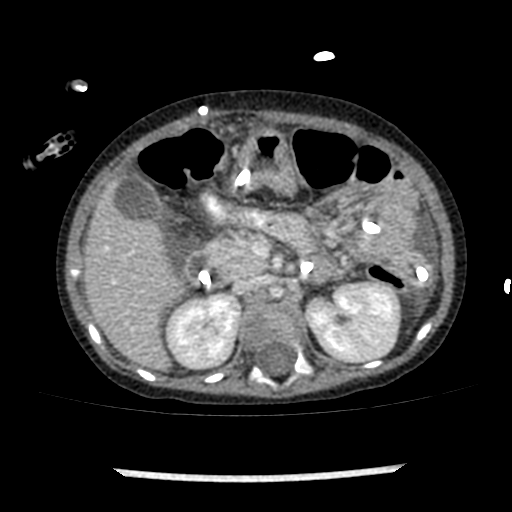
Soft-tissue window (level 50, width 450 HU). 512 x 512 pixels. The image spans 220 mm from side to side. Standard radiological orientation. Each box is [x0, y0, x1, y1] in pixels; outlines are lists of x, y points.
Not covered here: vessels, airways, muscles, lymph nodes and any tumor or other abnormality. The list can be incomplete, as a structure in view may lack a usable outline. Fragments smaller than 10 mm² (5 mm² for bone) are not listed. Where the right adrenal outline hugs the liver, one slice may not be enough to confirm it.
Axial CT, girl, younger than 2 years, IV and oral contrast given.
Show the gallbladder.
Outline 128,174 138,176 153,190 162,211 162,215 158,220 147,224 127,221 111,206 110,197 115,184.
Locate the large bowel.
Outline 195,125 211,129 226,143 224,159 216,167 216,175 213,178 186,189 172,191 155,183 139,170 135,157 142,147; outline 300,125 343,132 353,138 358,150 355,155 353,173 346,183 325,193 301,188 290,146 292,131; outline 377,262 404,275 409,280 408,289 404,292 399,292 386,283 369,278 366,274 366,268 367,266.
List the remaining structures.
Vertebral canal: outline 272,342 289,346 295,353 295,360 291,368 285,373 276,376 267,373 258,361 258,354 260,349 263,346
Liver: outline 113,177 117,179 109,193 110,208 130,224 158,226 173,271 187,290 186,296 171,307 163,323 162,343 173,363 168,373 120,352 100,327 88,302 84,277 85,241 102,190
Stomach: outline 261,123 279,128 287,138 298,184 298,190 292,198 276,197 267,185 261,185 242,197 233,197 222,190 222,182 232,168 249,130
Pancreas: outline 213,239 222,239 248,245 255,256 265,261 263,267 253,273 232,274 224,260 219,255 206,248 207,244
Duodenum: outline 198,249 204,249 218,256 223,261 232,277 227,284 210,292 198,291 190,285 184,274 182,264 185,258 191,252
Small bowel: outline 363,142 376,143 389,150 417,189 420,203 412,247 431,262 434,278 428,287 415,285 408,275 378,259 358,263 340,277 321,285 303,283 299,278 297,253 274,236 254,227 212,226 206,221 198,194 207,188 238,206 301,212 352,179
Right kidney: outline 216,293 233,296 241,307 231,352 219,365 202,369 186,368 176,360 166,343 165,331 168,320 171,314 190,298 198,296 206,299
Left kidney: outline 363,281 378,282 394,291 400,308 396,339 391,349 381,357 362,362 344,362 323,348 306,319 305,311 315,297 333,304 332,295 341,285
Bone: [71, 270, 78, 275]; [90, 327, 98, 341]; [139, 370, 153, 379]; [207, 374, 221, 381]; [251, 367, 273, 385]; [296, 355, 311, 374]; [366, 361, 381, 366]; [418, 324, 429, 337]
Body surface (skin): outline 249,91 321,96 347,102 378,116 406,136 429,159 453,197 463,227 467,256 459,307 439,346 416,367 384,385 329,399 287,403 219,404 146,397 105,375 83,349 68,324 56,279 58,238 72,196 93,162 127,128 162,108 210,93